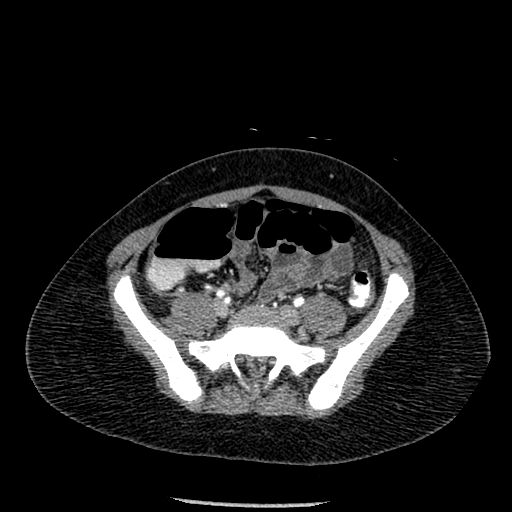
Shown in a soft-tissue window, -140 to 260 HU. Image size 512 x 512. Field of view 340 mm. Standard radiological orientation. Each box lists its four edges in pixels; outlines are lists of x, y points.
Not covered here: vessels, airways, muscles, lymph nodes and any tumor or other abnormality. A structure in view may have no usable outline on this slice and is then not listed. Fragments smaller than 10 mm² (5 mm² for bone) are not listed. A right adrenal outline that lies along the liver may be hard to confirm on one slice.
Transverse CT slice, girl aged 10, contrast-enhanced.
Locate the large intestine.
Outline (191, 205) (230, 205) (235, 208) (233, 252) (213, 271) (189, 272) (171, 289) (153, 289) (146, 280) (145, 268) (154, 237) (171, 215); outline (361, 269) (368, 272) (373, 283) (374, 292) (371, 303) (367, 307) (357, 310) (351, 307) (349, 303) (349, 279) (355, 272).
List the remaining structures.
Small intestine: outline (262, 197) (348, 213) (355, 222) (351, 243) (352, 271) (311, 287) (295, 289) (261, 304) (256, 296) (268, 266) (259, 260) (248, 269) (257, 279) (254, 286) (240, 297) (228, 291) (224, 285) (231, 279) (238, 279) (232, 260) (236, 250) (234, 228) (238, 206) (245, 200)
Skeleton: outline (125, 276) (129, 277) (135, 298) (144, 315) (173, 341) (182, 361) (194, 373) (195, 380) (201, 390) (200, 395) (195, 399) (190, 401) (182, 399) (170, 387) (168, 374) (161, 360) (116, 301) (114, 297) (115, 288) (120, 279); outline (240, 326) (278, 329) (296, 344) (321, 348) (324, 350) (324, 359) (309, 365) (298, 374) (286, 364) (271, 379) (269, 373) (276, 360) (272, 355) (256, 356) (237, 353) (234, 356) (234, 362) (239, 370) (237, 374) (228, 362) (212, 370) (190, 353) (191, 341) (216, 340) (234, 327); outline (391, 274) (397, 274) (401, 277) (407, 286) (407, 296) (349, 371) (342, 390) (334, 403) (324, 409) (314, 408) (308, 400) (311, 391) (318, 379) (332, 364) (338, 349) (358, 337) (374, 320) (381, 307)
Outer skin contour: outline (262, 147) (312, 150) (354, 166) (397, 200) (451, 259) (479, 307) (489, 339) (489, 356) (483, 372) (455, 415) (440, 429) (418, 441) (366, 459) (336, 465) (284, 465) (151, 449) (90, 429) (50, 405) (28, 371) (26, 333) (41, 295) (64, 263) (94, 230) (162, 177) (208, 156)